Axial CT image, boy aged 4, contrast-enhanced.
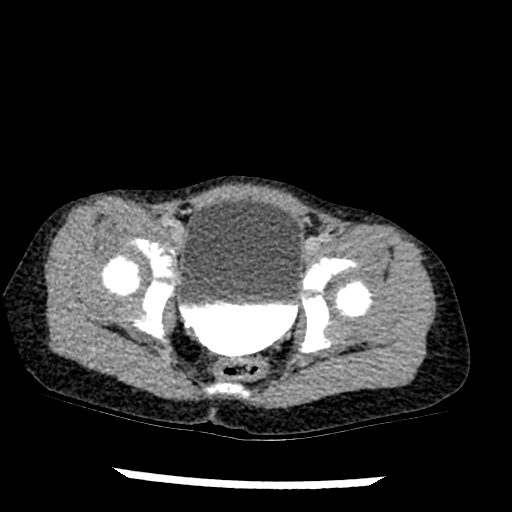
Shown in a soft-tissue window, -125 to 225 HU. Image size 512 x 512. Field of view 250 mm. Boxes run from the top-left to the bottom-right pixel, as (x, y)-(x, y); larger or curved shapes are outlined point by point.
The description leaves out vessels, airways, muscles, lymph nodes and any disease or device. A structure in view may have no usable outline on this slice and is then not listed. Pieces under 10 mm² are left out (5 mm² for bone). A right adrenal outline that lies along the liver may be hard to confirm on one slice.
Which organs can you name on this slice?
Right femoral head, urinary bladder, rectum and left femoral head.
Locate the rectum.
At (214, 355)-(268, 382).
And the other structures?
- Right femoral head: (100, 255)-(139, 296)
- Urinary bladder: outline (237, 197) (271, 201) (290, 211) (299, 221) (302, 232) (300, 297) (293, 322) (273, 342) (252, 353) (223, 355) (198, 340) (180, 312) (177, 293) (182, 247) (191, 216) (206, 204)
- Left femoral head: (336, 280)-(372, 318)
- Other bones: outline (137, 239) (146, 240) (150, 244) (154, 242) (157, 244) (159, 249) (162, 249) (159, 255) (168, 256) (171, 260) (169, 263) (170, 264) (166, 267) (171, 272) (172, 275) (157, 277) (154, 276) (150, 262) (151, 260) (138, 247) (135, 242); outline (154, 280) (173, 287) (170, 295) (165, 301) (161, 314) (161, 324) (163, 330) (161, 337) (156, 337) (135, 325) (135, 320) (141, 320) (142, 317) (146, 315) (146, 311) (143, 308) (143, 300) (148, 288); (208, 383)-(248, 395); (301, 296)-(330, 352); outline (322, 258) (337, 258) (350, 260) (355, 265) (350, 265) (334, 274) (333, 273) (320, 291) (313, 289) (305, 289) (303, 281) (306, 274) (315, 264) (318, 264)
- Skin surface: outline (231, 175) (284, 182) (325, 200) (377, 214) (425, 244) (443, 264) (463, 318) (469, 365) (461, 385) (442, 401) (410, 413) (308, 433) (255, 435) (213, 425) (167, 423) (136, 417) (61, 395) (41, 384) (22, 358) (3, 294) (43, 223) (62, 206) (91, 194) (123, 189) (171, 189)